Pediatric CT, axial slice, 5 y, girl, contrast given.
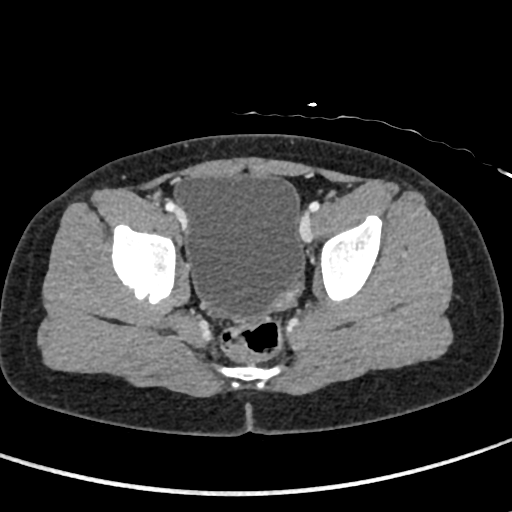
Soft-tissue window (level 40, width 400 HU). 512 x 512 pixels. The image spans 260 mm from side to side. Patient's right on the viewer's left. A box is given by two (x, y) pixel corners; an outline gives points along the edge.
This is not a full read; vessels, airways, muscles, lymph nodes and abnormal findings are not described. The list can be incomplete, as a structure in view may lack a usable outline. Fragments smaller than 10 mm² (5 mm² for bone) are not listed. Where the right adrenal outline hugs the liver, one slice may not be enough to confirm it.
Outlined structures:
Urinary bladder: outline (216, 174) (275, 175) (289, 181) (297, 191) (303, 268) (275, 305) (258, 317) (240, 319) (216, 313) (201, 301) (194, 286) (185, 239) (186, 215) (174, 197) (174, 188) (187, 176). Rectum at outline (264, 320) (276, 322) (281, 331) (282, 346) (273, 357) (261, 362) (237, 362) (225, 354) (222, 347) (222, 335) (227, 328). Bones at outline (120, 225) (136, 232) (167, 238) (173, 245) (175, 252) (173, 284) (169, 293) (157, 302) (139, 298) (122, 281) (114, 268) (112, 260) (114, 231); outline (227, 368) (259, 368) (263, 370) (274, 369) (276, 371) (274, 374) (264, 379) (244, 379) (226, 374) (224, 371); outline (370, 216) (377, 217) (381, 222) (379, 247) (373, 265) (363, 284) (355, 293) (343, 299) (334, 299) (328, 294) (322, 276) (322, 250) (329, 240) (360, 225). Skin surface at outline (236, 133) (295, 134) (370, 150) (415, 169) (466, 209) (487, 247) (503, 306) (499, 354) (491, 371) (476, 387) (413, 413) (346, 429) (288, 435) (189, 437) (116, 427) (53, 411) (26, 400) (1, 379) (1, 280) (32, 218) (79, 179) (113, 160) (182, 140).